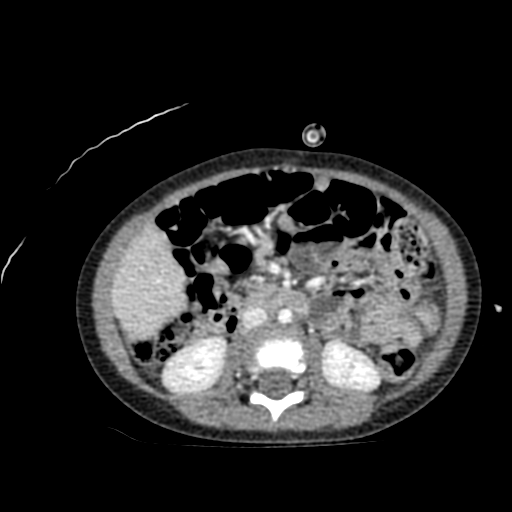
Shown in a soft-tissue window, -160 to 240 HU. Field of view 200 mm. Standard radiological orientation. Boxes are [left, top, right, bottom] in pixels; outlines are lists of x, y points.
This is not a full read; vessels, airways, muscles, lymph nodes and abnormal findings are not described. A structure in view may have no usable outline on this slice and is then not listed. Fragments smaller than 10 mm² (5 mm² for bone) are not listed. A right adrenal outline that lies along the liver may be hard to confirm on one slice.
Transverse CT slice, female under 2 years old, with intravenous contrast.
Anatomy:
[{"structure": "vertebral canal", "location": ["[259, 372, 291, 398]"]},
{"structure": "liver", "location": ["outline 147,227 154,227 159,232 179,268 185,297 182,307 153,331 129,338 113,309 112,285 125,251"]},
{"structure": "spleen", "location": ["[415, 299, 433, 328]"]},
{"structure": "duodenum", "location": ["outline 280,290 294,290 305,297 310,306 310,316 304,320 301,319 293,308 288,304 285,304 274,311 264,307 250,307 246,304 247,298 252,294 268,296"]},
{"structure": "small bowel", "location": ["outline 323,175 357,182 373,193 375,206 370,230 391,235 401,269 421,286 421,293 411,309 423,334 419,344 400,338 379,344 362,344 340,337 326,338 309,323 313,316 310,302 313,294 343,285 368,287 378,279 377,273 309,275 298,271 286,258 267,257 258,273 242,283 230,285 215,269 213,264 223,240 245,238 253,244 258,243 276,224 280,212 313,192"]},
{"structure": "large bowel", "location": ["outline 272,168 310,171 315,175 315,184 310,191 275,209 258,223 248,226 213,223 207,228 208,235 218,245 211,267 220,281 241,301 236,333 196,337 180,346 160,365 138,365 128,349 130,343 157,333 186,309 188,301 183,270 154,221 155,213 216,181", "outline 380,195 386,195 396,200 423,230 437,260 438,269 434,279 421,281 411,275 402,265 393,234 387,229 381,231 373,229", "[376, 342, 419, 383]"]},
{"structure": "right kidney", "location": ["outline 213,336 222,337 226,344 224,360 214,384 194,393 181,393 169,389 163,381 163,373 168,361 191,342"]},
{"structure": "left kidney", "location": ["[321, 339, 380, 391]"]},
{"structure": "bone", "location": ["[248, 339, 305, 373]", "outline 296,391 300,391 303,393 302,399 286,407 275,420 273,419 271,412 264,405 252,403 250,400 251,395 255,392 262,394 272,400 280,400 288,394"]},
{"structure": "body surface (skin)", "location": ["outline 310,146 358,156 396,172 432,196 462,228 479,266 482,307 475,337 460,368 447,386 422,409 359,443 348,445 234,447 177,433 140,417 121,403 97,377 78,334 76,284 93,242 130,201 160,180 193,164 245,148 303,149"]}]